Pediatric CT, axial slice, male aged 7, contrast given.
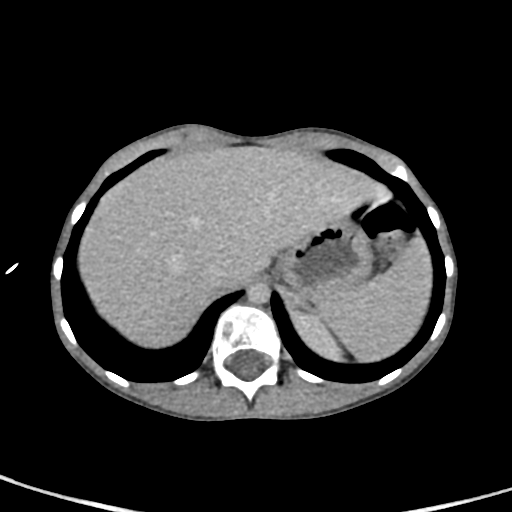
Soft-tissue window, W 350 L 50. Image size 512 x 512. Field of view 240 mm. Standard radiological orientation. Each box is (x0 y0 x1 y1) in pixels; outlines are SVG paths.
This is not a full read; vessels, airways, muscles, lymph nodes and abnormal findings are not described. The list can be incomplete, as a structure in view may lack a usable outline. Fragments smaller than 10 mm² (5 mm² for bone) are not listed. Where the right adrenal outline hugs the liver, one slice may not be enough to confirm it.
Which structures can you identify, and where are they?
Spinal canal: (230 350 264 379)
Right lung: outline M148 153L156 154L119 178L96 199L77 242L73 279L89 319L118 346L136 353H160L177 348L192 335L213 304L236 295L218 313L199 364L180 377L162 381L127 379L101 365L78 342L66 318L62 297L64 255L74 227L102 185L113 174Z
Left lung: outline M336 150H350L368 158L386 174L409 187L425 209L435 231L445 271L441 309L425 342L402 365L368 381L327 379L301 367L284 344L272 309L273 299L276 298L303 347L316 358L338 366H373L390 360L416 339L430 315L434 303L436 268L428 240L404 200L387 183L331 157L330 154Z
Liver: outline M232 147H261L309 156L366 178L387 193L360 203L281 247L259 273L204 297L189 316L180 335L171 343L160 346L139 343L100 312L82 278L79 249L87 226L103 198L142 168L171 157Z
Spleen: outline M415 237L423 240L431 263V286L419 325L411 338L389 355L360 361L329 326L317 304L351 292L383 274Z
Stomach: outline M335 221L352 224L364 234L372 254L370 273L363 283L338 295L321 299L307 298L287 283L277 270L276 260L306 235Z
Large intestine: outline M384 196L394 198L403 207L414 221L416 230L393 259L382 266L367 235L350 218V214L360 205Z
Left adrenal gland: (287 292 318 313)
Left kidney: outline M294 310L312 314L323 324L337 343L342 356L341 360H333L327 358L311 349L303 341L296 330L290 314Z
Skeleton: (54 258 62 278); (61 319 75 343); (72 203 85 223); (106 372 128 386); (175 373 197 384); outline M235 306L255 308L264 313L271 320L279 341L278 356L275 361L269 354L253 347L236 349L222 361L221 365L225 370L245 382L253 381L272 366H276L275 383L260 385L250 398L234 385L225 386L214 364L213 344L219 321L228 310Z; (298 370 321 382); (379 369 400 384); (392 166 407 179); (428 207 439 227); (431 314 445 339); (445 256 452 275)
Outer skin contour: outline M182 124H201L248 135L297 128H326L383 150L403 163L436 211L453 262L447 328L434 352L411 377L375 399L326 416L203 421L161 413L118 394L101 382L71 351L58 325L55 289L56 261L70 215L101 169L117 152L155 132Z